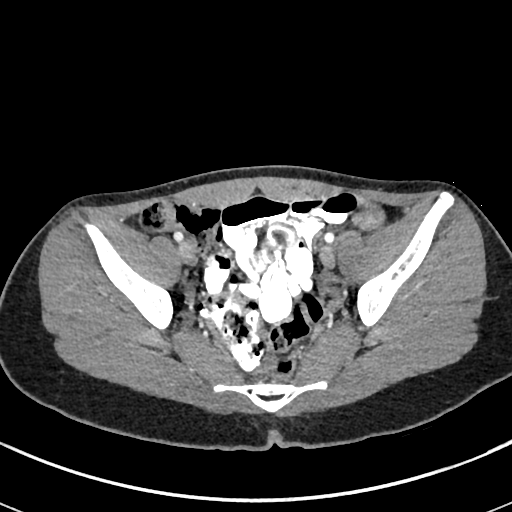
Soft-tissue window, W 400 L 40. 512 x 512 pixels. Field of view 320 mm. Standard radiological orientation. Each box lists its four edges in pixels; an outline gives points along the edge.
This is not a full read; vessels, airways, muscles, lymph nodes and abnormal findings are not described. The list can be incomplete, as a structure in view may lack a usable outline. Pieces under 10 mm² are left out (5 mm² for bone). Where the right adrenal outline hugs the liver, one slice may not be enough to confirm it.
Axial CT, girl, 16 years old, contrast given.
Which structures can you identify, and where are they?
[{"structure": "large intestine", "location": ["left=139, top=199, right=221, bottom=239", "outline (323, 269) (342, 279) (342, 306) (337, 311) (329, 311) (315, 324) (310, 334) (301, 339) (289, 351) (283, 353) (267, 351) (270, 326) (286, 319) (291, 314) (293, 300) (298, 295) (316, 290) (314, 276) (318, 275)", "left=351, top=200, right=386, bottom=231"]},
{"structure": "small intestine", "location": ["outline (343, 191) (354, 192) (365, 199) (344, 222) (327, 224) (313, 235) (313, 288) (296, 294) (291, 301) (290, 313) (268, 326) (261, 361) (251, 373) (245, 372) (212, 335) (196, 309) (197, 295) (204, 297) (208, 293) (205, 265) (198, 254) (196, 238) (221, 222) (225, 206) (243, 202) (255, 194) (291, 201) (323, 198) with a hole (220, 241) (233, 249) (230, 258) (218, 252)"]},
{"structure": "rectum", "location": ["left=251, top=352, right=296, bottom=383"]},
{"structure": "skeleton", "location": ["outline (87, 224) (94, 225) (125, 263) (137, 274) (163, 288) (168, 293) (172, 304) (172, 315) (169, 323) (164, 328) (158, 328) (148, 321) (133, 302) (108, 277) (87, 231)", "outline (320, 381) (324, 381) (327, 384) (324, 389) (314, 388) (303, 391) (275, 411) (268, 411) (256, 405) (244, 393) (229, 389) (225, 389) (222, 391) (216, 391) (214, 389) (214, 387) (219, 384) (224, 386) (256, 385) (259, 383) (284, 385) (290, 384) (295, 387) (301, 387) with a hole (270, 392) (278, 394) (283, 393) (285, 395) (281, 399) (273, 401) (261, 400) (256, 395) (257, 393) (267, 395)", "outline (442, 192) (447, 192) (453, 198) (453, 202) (439, 219) (426, 254) (420, 264) (397, 289) (381, 316) (372, 325) (366, 325) (362, 321) (357, 307) (359, 289) (367, 281) (383, 273) (404, 252)"]},
{"structure": "outer skin contour", "location": ["outline (263, 165) (305, 166) (378, 180) (433, 180) (461, 191) (510, 245) (510, 377) (449, 413) (401, 433) (322, 449) (218, 451) (159, 445) (78, 423) (31, 399) (1, 371) (1, 286) (29, 242) (63, 206) (90, 194) (136, 190) (214, 170)"]}]